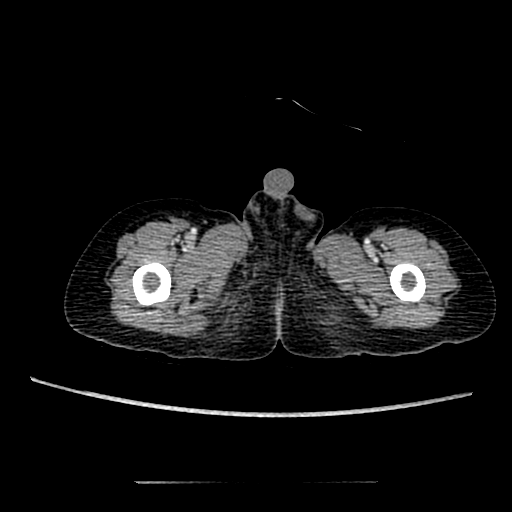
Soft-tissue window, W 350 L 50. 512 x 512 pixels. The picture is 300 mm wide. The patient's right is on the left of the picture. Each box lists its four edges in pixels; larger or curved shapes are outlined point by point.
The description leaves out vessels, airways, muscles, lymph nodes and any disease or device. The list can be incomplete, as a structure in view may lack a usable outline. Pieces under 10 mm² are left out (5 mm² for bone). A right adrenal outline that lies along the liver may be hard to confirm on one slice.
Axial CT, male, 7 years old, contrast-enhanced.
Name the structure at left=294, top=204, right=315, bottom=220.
Gonad (testis).
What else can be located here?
- Bones: outline (154, 262) (160, 263) (168, 271) (170, 275) (170, 291) (166, 299) (146, 305) (140, 303) (136, 298) (133, 290) (132, 278) (138, 268) (147, 263); outline (401, 263) (409, 263) (416, 266) (421, 271) (424, 277) (426, 286) (424, 293) (416, 301) (400, 299) (395, 294) (390, 284) (391, 271) (394, 267)
- Skin surface: outline (275, 170) (282, 170) (290, 176) (298, 198) (318, 212) (329, 225) (336, 225) (360, 210) (379, 206) (412, 208) (444, 221) (474, 251) (491, 280) (495, 312) (489, 326) (466, 343) (444, 345) (412, 356) (316, 359) (280, 349) (245, 361) (177, 359) (132, 351) (90, 339) (70, 326) (64, 310) (68, 280) (90, 240) (112, 216) (133, 204) (159, 198) (184, 198) (212, 208) (237, 212) (266, 176)